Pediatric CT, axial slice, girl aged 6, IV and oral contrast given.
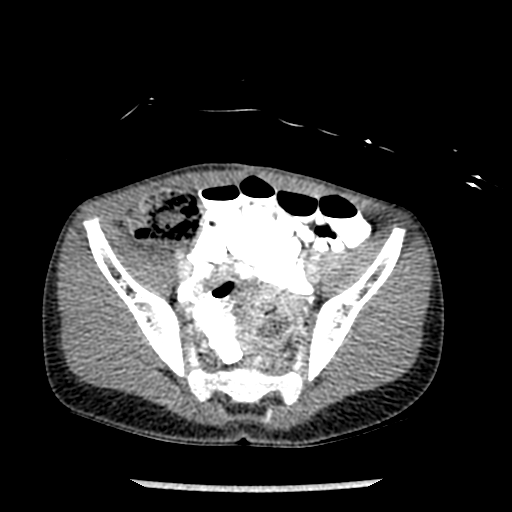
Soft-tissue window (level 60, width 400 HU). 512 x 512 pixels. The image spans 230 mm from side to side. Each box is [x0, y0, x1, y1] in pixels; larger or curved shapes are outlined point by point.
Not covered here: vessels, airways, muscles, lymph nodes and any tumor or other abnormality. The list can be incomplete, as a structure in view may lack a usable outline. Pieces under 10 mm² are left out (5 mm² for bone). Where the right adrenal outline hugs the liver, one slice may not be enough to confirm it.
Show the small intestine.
Outline 248,176 259,176 289,193 344,196 368,218 372,233 361,245 331,253 320,261 317,265 318,289 311,298 298,299 276,284 255,295 236,323 239,358 224,363 211,358 184,303 177,296 177,287 183,276 183,257 206,228 205,204 200,190.
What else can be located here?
- Large intestine: outline 163,187 190,190 203,202 204,226 191,248 145,246 138,242 125,226 127,214 135,200 146,192; outline 272,288 282,288 295,298 299,307 297,337 286,351 278,355 250,355 244,349 244,312 257,294
- Bones: outline 94,218 98,219 108,245 125,270 142,287 163,298 175,314 187,376 197,368 208,374 243,368 265,376 281,376 294,371 304,378 295,401 288,405 278,389 270,390 252,402 237,401 221,389 213,389 201,401 192,391 188,379 178,375 149,344 126,303 98,267 84,225 85,221; [188, 347, 198, 367]; outline 394,228 400,228 404,232 393,269 377,289 378,292 357,313 350,330 333,356 309,381 307,372 310,346 317,314 329,299 359,279 359,276 373,263
- Skin surface: outline 204,163 232,163 299,174 344,192 396,204 419,221 437,261 443,293 444,333 436,371 426,389 410,406 377,425 325,443 274,448 161,441 80,416 58,399 44,364 42,298 48,265 65,222 79,205 96,195 177,168